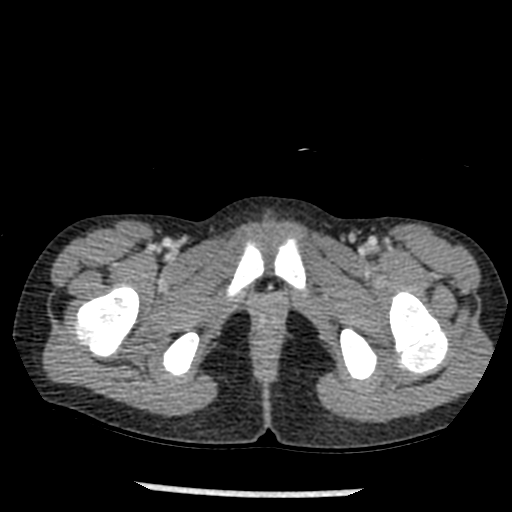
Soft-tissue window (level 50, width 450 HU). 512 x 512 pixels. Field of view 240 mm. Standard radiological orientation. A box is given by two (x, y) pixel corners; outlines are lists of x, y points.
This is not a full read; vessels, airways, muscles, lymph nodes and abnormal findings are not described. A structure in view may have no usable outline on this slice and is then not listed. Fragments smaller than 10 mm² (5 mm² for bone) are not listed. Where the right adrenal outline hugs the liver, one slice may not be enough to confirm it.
Axial CT, 7 y, girl, with intravenous and oral contrast.
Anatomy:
- Upper right femur: outline (122, 286) (130, 287) (138, 296) (135, 319) (111, 356) (92, 355) (77, 338) (77, 310) (90, 300); area 7.0 cm²
- Upper left femur: outline (401, 291) (409, 292) (420, 300) (440, 326) (447, 340) (447, 350) (442, 360) (437, 366) (427, 371) (410, 371) (402, 367) (399, 362) (389, 311) (394, 296); area 7.3 cm²
- Remaining bones: (163, 332)-(199, 375); outline (249, 243) (252, 244) (259, 251) (263, 262) (263, 271) (260, 275) (254, 278) (237, 293) (229, 295) (228, 288) (232, 282) (234, 274); (274, 239)-(305, 289); (340, 329)-(376, 379)
- Body surface (skin): outline (256, 196) (302, 200) (344, 217) (403, 217) (436, 222) (465, 234) (485, 252) (505, 290) (506, 308) (483, 372) (464, 403) (444, 426) (414, 439) (357, 450) (300, 448) (273, 439) (237, 445) (197, 445) (124, 431) (59, 406) (42, 394) (19, 351) (14, 321) (26, 279) (55, 236) (75, 222) (93, 216) (159, 214) (196, 219) (238, 200)